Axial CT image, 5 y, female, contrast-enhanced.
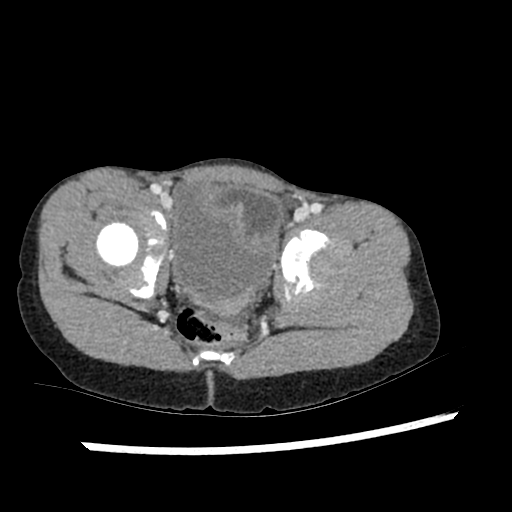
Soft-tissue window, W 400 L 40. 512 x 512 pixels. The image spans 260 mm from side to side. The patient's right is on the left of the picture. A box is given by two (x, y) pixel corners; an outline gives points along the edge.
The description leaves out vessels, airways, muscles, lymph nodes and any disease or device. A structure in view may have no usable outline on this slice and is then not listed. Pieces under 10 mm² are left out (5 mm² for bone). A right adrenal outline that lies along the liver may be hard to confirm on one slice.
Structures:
| Structure | Location |
|---|---|
| Right femoral head | outline (110, 222) (120, 222) (126, 224) (133, 230) (137, 237) (138, 245) (135, 256) (131, 261) (124, 265) (115, 266) (107, 263) (101, 257) (98, 251) (97, 241) (100, 231); 3.8 cm² |
| Rectum | outline (186, 303) (216, 316) (231, 319) (247, 319) (249, 325) (245, 340) (235, 347) (221, 349) (202, 348) (186, 342) (177, 333) (173, 325) (176, 310) (179, 306); 6.3 cm² |
| Urinary bladder | outline (182, 181) (199, 182) (219, 208) (238, 208) (241, 230) (246, 236) (274, 242) (277, 248) (275, 261) (259, 287) (214, 301) (198, 300) (183, 288) (174, 265) (174, 189); 21.7 cm² |
| Uterus and cervix | outline (249, 293) (251, 294) (251, 300) (249, 304) (244, 310) (232, 317) (222, 316) (204, 310) (195, 305) (192, 301) (195, 300) (204, 303) (211, 303) (234, 298); 2.0 cm² |
| Small intestine | outline (202, 182) (240, 184) (276, 195) (283, 203) (285, 211) (278, 235) (274, 239) (263, 239) (247, 235) (242, 229) (243, 217) (240, 208) (229, 209) (216, 204) (210, 190); 7.0 cm² |
| Other bones | outline (147, 256) (150, 256) (156, 261) (160, 258) (161, 259) (155, 276) (152, 294) (149, 297) (140, 297) (133, 294) (130, 290) (139, 290) (143, 286) (148, 285) (148, 283) (144, 279) (144, 274) (141, 269); (148, 239)-(157, 244); (152, 211)-(165, 229); (200, 351)-(233, 364); outline (304, 230) (317, 231) (325, 235) (327, 241) (324, 242) (324, 246) (314, 251) (306, 262) (308, 275) (312, 281) (313, 287) (308, 291) (305, 291) (305, 287) (303, 286) (296, 293) (296, 286) (300, 279) (296, 275) (295, 280) (292, 282) (285, 278) (281, 266) (281, 258) (284, 249) (290, 240) (294, 237) (299, 238) (300, 233) |
| Skin surface | outline (216, 158) (253, 162) (304, 188) (368, 200) (399, 217) (417, 239) (437, 305) (439, 333) (430, 354) (410, 370) (371, 389) (295, 412) (236, 415) (211, 410) (151, 410) (104, 399) (70, 382) (34, 343) (18, 306) (20, 247) (34, 208) (53, 186) (84, 170) (104, 166) (168, 170) |